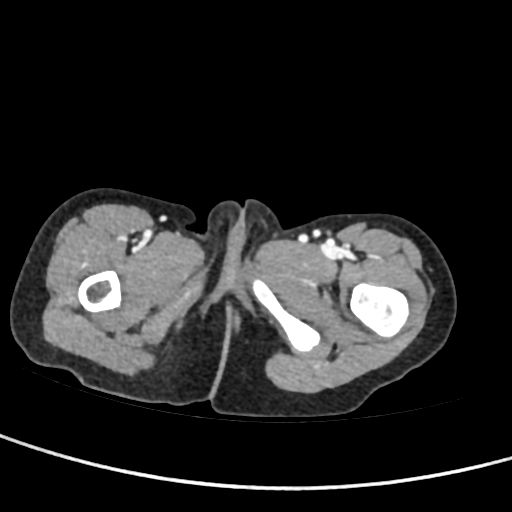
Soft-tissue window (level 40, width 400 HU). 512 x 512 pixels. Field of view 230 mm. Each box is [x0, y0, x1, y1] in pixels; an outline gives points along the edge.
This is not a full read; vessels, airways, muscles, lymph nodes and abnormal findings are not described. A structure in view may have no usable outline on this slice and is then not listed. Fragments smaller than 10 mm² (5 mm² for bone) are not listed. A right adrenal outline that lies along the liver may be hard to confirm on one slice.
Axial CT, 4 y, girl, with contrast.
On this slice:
Upper right femur: [78, 270, 120, 311]
Upper left femur: [350, 283, 408, 336]
Remaining bones: outline 256,280 259,280 266,285 286,312 309,326 319,335 317,344 307,351 301,351 293,346 283,326 256,295 253,288 254,282
Body surface (skin): outline 97,188 136,192 173,202 200,215 225,202 250,200 263,204 289,223 350,213 383,213 403,218 432,240 451,273 456,309 449,335 425,363 380,389 357,408 333,416 242,417 202,405 144,403 93,390 62,372 35,363 23,352 12,332 10,303 23,262 46,219 68,199